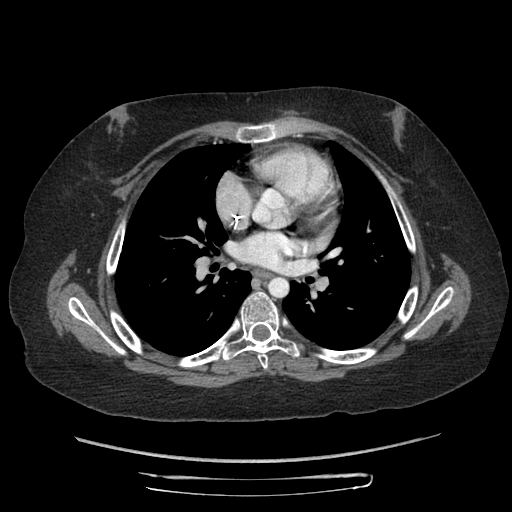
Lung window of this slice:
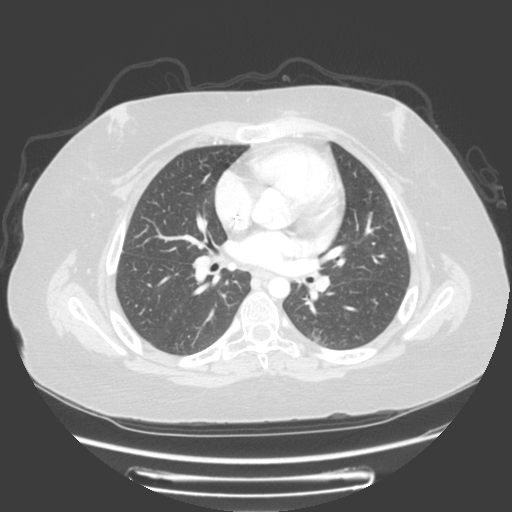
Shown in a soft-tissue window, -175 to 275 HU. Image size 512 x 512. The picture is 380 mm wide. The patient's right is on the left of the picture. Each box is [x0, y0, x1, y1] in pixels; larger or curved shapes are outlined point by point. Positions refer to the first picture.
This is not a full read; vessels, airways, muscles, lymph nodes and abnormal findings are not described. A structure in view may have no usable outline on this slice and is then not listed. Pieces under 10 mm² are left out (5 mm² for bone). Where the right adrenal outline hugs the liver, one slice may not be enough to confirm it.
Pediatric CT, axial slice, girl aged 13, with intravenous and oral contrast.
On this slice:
Right breast at outline 190,93 222,94 227,102 226,116 175,133 115,177 96,175 81,161 81,135 107,111 138,100. The right lung is at outline 216,144 245,144 248,149 223,172 215,186 215,211 227,237 222,243 213,245 215,252 210,250 195,259 194,275 199,283 209,276 211,283 215,284 222,269 242,270 250,274 251,288 231,323 217,339 200,351 174,355 157,349 129,323 116,295 116,270 130,218 150,181 181,152 with a hole 198,216 206,221 205,233 197,227 with a hole 186,234 199,241 205,238 205,247 201,249 178,237 with a hole 204,283 208,286 196,294 195,290. Heart at outline 288,142 324,151 335,166 342,189 341,214 333,236 322,251 317,266 299,274 246,265 232,258 224,249 229,236 215,203 218,183 234,162 258,148. Vertebral canal: [253, 325, 269, 340]. Esophagus at [253, 269, 271, 279]. Left lung: outline 330,142 351,153 381,185 409,255 409,284 393,319 374,339 351,349 331,349 309,339 294,326 282,308 291,283 296,282 309,289 309,298 306,297 305,302 314,312 313,301 330,284 328,276 320,273 320,265 339,256 344,249 337,245 328,250 344,209 344,188 330,151 with a hole 340,257 344,262 338,266 336,262. Left breast at outline 305,87 335,87 397,102 417,116 443,144 452,160 451,173 437,183 418,181 402,173 349,132 302,114 295,99 298,91. Bone: outline 71,298 76,298 81,303 93,323 114,344 122,349 124,351 123,353 118,352 93,325 78,319 72,314 69,308 69,302; outline 121,223 124,225 121,249 118,255 115,269 112,272 108,272 106,265 108,253 114,241 116,230; outline 112,312 118,315 137,337 139,340 140,352 137,352 130,348 118,335 112,323; outline 255,292 263,293 275,307 277,334 284,339 293,341 298,355 291,355 278,348 270,349 264,353 269,363 265,368 257,362 258,353 255,350 244,350 233,357 224,359 222,356 224,349 222,348 216,359 195,366 180,364 184,358 197,354 214,344 233,326 236,320 239,326 223,340 227,343 242,337 244,335 242,305 with a hole 261,324 265,325 270,331 269,337 263,341 255,340 251,335 253,328; [236, 124, 275, 143]; [283, 320, 288, 326]; [320, 349, 374, 363]; outline 376,172 379,172 384,177 400,199 401,206 407,216 411,232 413,234 413,241 415,245 415,248 413,250 406,243 399,219 396,215 393,206 393,202; outline 413,288 417,289 415,305 410,316 404,322 399,317 398,314 406,295; outline 447,288 451,288 452,290 450,292 451,296 449,301 443,307 431,315 412,335 409,337 405,337 407,333 416,328 426,318 439,295. Body surface (skin): outline 309,86 346,88 398,102 433,132 469,182 499,244 509,285 499,332 481,372 452,393 411,407 265,421 150,421 109,415 76,403 39,382 26,364 22,336 12,318 8,294 12,272 24,243 26,205 34,187 62,149 103,114 129,102 175,94 260,92.